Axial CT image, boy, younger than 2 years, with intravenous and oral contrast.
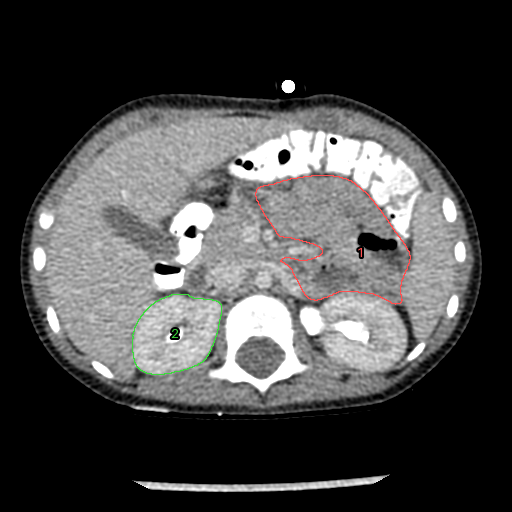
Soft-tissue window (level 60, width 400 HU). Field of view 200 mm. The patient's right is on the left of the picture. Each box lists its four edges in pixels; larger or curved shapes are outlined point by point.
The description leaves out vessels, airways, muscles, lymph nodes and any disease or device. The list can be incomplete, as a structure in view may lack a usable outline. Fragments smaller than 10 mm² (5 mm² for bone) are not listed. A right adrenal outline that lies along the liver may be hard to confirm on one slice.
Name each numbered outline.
1: small intestine
2: right kidney
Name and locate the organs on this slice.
Liver: outline (198, 117) (287, 119) (297, 120) (301, 125) (279, 131) (204, 171) (159, 223) (152, 223) (118, 203) (108, 203) (101, 208) (103, 225) (147, 259) (155, 286) (152, 298) (131, 329) (130, 351) (135, 373) (124, 378) (84, 353) (56, 314) (45, 277) (46, 252) (56, 213) (72, 182) (116, 140) (151, 126)
Gallbladder: outline (108, 205) (126, 208) (153, 227) (170, 235) (177, 244) (177, 252) (171, 257) (156, 259) (137, 249) (115, 234) (103, 222) (102, 210)
Right kidney: outline (171, 294) (188, 294) (194, 298) (218, 301) (221, 304) (221, 315) (217, 333) (208, 355) (197, 365) (171, 373) (146, 373) (134, 362) (134, 327) (151, 304)
Large intestine: outline (294, 129) (364, 136) (377, 140) (398, 155) (427, 187) (413, 204) (411, 238) (404, 239) (372, 197) (348, 177) (323, 173) (256, 183) (226, 175) (220, 184) (208, 189) (200, 198) (209, 205) (213, 217) (203, 234) (201, 249) (185, 268) (181, 287) (159, 289) (154, 282) (150, 262) (169, 260) (178, 254) (179, 244) (170, 231) (168, 216) (184, 194) (216, 166) (272, 136)
Duodenum: left=183, top=252, right=211, bottom=293
Pancreas: left=202, top=205, right=263, bottom=265
Spinal canal: left=234, top=336, right=285, bottom=379
Small intestine: outline (311, 175) (333, 175) (354, 182) (374, 201) (403, 241) (410, 259) (401, 281) (400, 303) (357, 291) (339, 291) (321, 299) (310, 299) (302, 291) (292, 270) (280, 261) (284, 257) (310, 259) (322, 250) (312, 243) (279, 236) (256, 200) (256, 189)
Left kidney: outline (342, 292) (368, 294) (380, 298) (401, 318) (407, 332) (407, 342) (401, 358) (389, 370) (368, 372) (353, 369) (337, 362) (324, 351) (321, 341) (324, 334) (341, 334) (348, 341) (370, 344) (372, 330) (361, 317) (328, 318) (322, 314) (323, 303)
Spleen: outline (427, 191) (435, 193) (449, 223) (454, 250) (454, 276) (443, 313) (429, 336) (420, 340) (412, 330) (402, 285) (413, 254) (414, 207) (419, 196)
Bones: left=33, top=247, right=45, bottom=270; left=39, top=213, right=53, bottom=228; left=47, top=306, right=59, bottom=332; left=92, top=361, right=112, bottom=377; outline (253, 295) (271, 297) (285, 306) (293, 330) (291, 344) (298, 361) (306, 366) (301, 371) (272, 382) (263, 391) (247, 381) (232, 382) (226, 378) (210, 375) (210, 372) (218, 370) (226, 362) (228, 344) (225, 326) (229, 312) (239, 302) with a hole (252, 335) (270, 337) (285, 352) (285, 359) (279, 367) (262, 380) (245, 372) (234, 361) (237, 349); left=407, top=342, right=424, bottom=360; left=442, top=198, right=456, bottom=222; left=446, top=295, right=458, bottom=317; left=454, top=241, right=465, bottom=261
Skin surface: outline (178, 93) (258, 99) (314, 94) (345, 96) (395, 119) (433, 151) (455, 179) (471, 209) (481, 251) (481, 279) (475, 306) (463, 332) (429, 372) (408, 389) (378, 403) (260, 417) (129, 407) (94, 392) (52, 357) (34, 329) (20, 279) (22, 233) (30, 207) (53, 170) (102, 117) (137, 98)